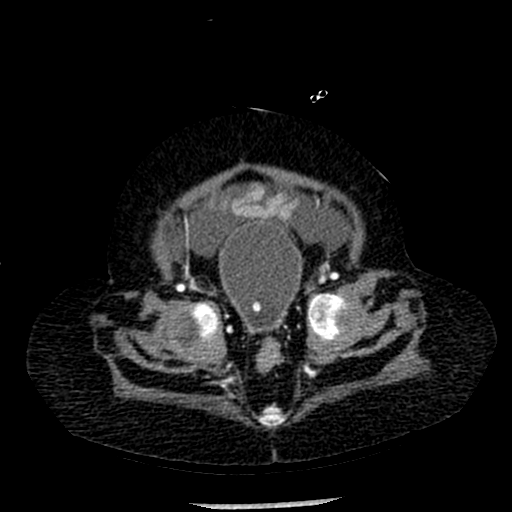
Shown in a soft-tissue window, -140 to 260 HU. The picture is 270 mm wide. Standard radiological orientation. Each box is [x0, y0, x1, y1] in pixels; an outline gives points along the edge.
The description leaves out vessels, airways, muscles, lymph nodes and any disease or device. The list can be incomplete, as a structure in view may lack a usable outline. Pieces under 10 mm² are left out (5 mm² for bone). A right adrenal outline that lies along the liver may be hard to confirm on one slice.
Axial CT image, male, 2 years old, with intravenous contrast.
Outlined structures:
Small intestine: outline 254,180 261,181 267,193 272,196 286,191 291,196 300,198 299,205 286,223 276,217 248,218 228,210 219,211 208,207 208,200 212,193 222,192 236,183 248,186
Urinary bladder: outline 254,221 273,224 286,234 299,253 301,270 297,291 278,324 251,332 222,283 220,253 237,227
Rectum: [254, 336, 284, 377]
Skeleton: outline 200,304 204,304 211,309 215,314 217,322 215,329 204,336 202,335 203,327 193,313 195,308; [261, 415, 282, 423]; [309, 294, 342, 339]
Outer skin contour: outline 248,109 286,112 318,122 348,140 374,165 393,194 413,260 423,269 472,292 489,312 495,330 489,359 467,399 443,421 379,445 314,461 258,467 196,465 126,453 83,439 59,419 30,375 26,348 32,325 55,295 103,269 114,209 122,188 138,163 158,143 189,124